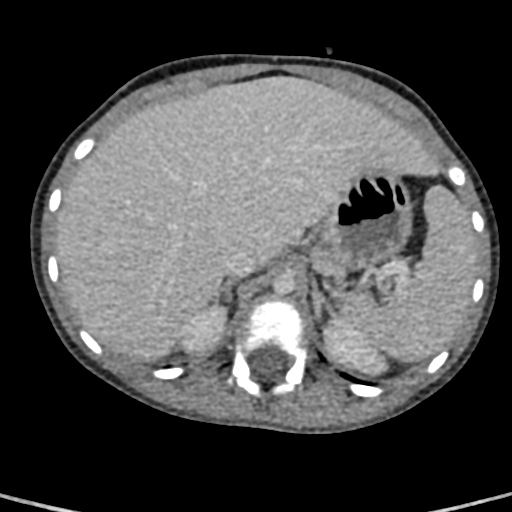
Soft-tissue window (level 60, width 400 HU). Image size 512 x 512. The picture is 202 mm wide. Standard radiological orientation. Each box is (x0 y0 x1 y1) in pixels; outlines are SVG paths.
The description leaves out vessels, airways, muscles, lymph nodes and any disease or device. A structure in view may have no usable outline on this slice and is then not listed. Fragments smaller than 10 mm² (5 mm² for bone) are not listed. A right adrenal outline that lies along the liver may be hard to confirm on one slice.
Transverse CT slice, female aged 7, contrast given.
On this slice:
Spinal canal: outline M262 348H276L285 355L287 359V368L283 373L274 377H263L254 372L250 360L252 355L257 350Z
Liver: outline M276 77L301 79L325 86L386 116L416 140L438 172L425 175L384 167L359 171L321 218L264 262L255 263L244 251L228 256L219 285L185 319L173 345L163 356L139 359L106 345L78 315L60 270L57 227L72 180L97 147L130 118L225 86Z
Spleen: outline M433 186H441L451 192L467 214L475 243L473 275L465 310L452 335L429 355L405 361L388 354L369 339L341 311L335 297L342 292L365 291L379 304L391 298L400 279L422 258L428 226L424 199Z
Stomach: outline M369 171L386 172L401 182L409 200L410 230L404 244L393 254L364 267L350 269L332 252L321 232L345 188L356 177Z
Pancreas: outline M317 245L324 246L334 258L343 266L346 273L344 280L340 281L332 277L326 276L316 271L312 267L311 252L313 247Z; (381 277 391 295)
Right adrenal gland: (215 281 231 302)
Left adrenal gland: (310 276 335 321)
Right kidney: outline M216 305L224 306L226 309L225 328L221 339L214 348L205 353L191 354L186 352L182 348L180 342L182 328L186 321L200 310Z
Left kidney: outline M335 318H342L349 322L382 353L388 364L387 369L383 373L368 374L356 371L343 365L330 355L324 342L323 328L326 322Z
Bones: (48 259 57 278); (50 192 59 209); (75 140 92 157); (82 333 99 351); (157 368 180 378); (233 354 257 393); outline M269 302L288 304L297 313L300 322L298 345L305 354L303 369L300 380L287 391H279L278 388L286 381V376L295 362V357L271 338L253 346L248 344L251 335L252 316L259 306Z; (352 385 378 396); (429 353 445 371); (450 168 463 183); (472 214 483 229); (474 282 482 298)
Skin surface: outline M228 52L305 54L340 64H361L396 78L431 107L469 158L487 191L499 234V279L485 330L469 358L453 377L432 395L390 419L339 433L304 435L178 417L119 391L89 371L66 348L48 318L32 271L30 218L40 181L60 145L111 94L139 74L182 58Z